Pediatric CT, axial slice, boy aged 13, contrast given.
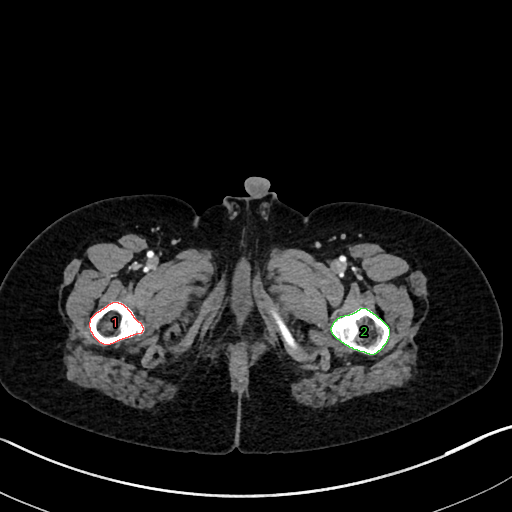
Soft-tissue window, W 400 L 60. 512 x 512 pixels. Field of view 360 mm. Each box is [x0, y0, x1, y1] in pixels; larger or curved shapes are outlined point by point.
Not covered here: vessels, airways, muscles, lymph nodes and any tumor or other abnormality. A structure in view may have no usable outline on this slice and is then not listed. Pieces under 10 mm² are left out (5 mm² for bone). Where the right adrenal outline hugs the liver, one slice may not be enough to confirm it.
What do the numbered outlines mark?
1: upper right femur
2: upper left femur
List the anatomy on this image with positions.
Upper right femur: [89, 302, 143, 344]; area 7.8 cm²
Upper left femur: [330, 308, 389, 354]; area 9.4 cm²
Remaining bones: outline 277,319 286,328 293,341 293,345 288,343 284,337
Body surface (skin): outline 253,178 264,180 284,203 301,212 337,202 375,204 417,214 455,238 483,272 501,316 501,354 495,371 484,386 432,417 367,441 309,453 232,451 215,456 158,451 99,437 42,415 1,387 1,278 49,225 88,204 137,194 171,196 197,210 204,210 236,196